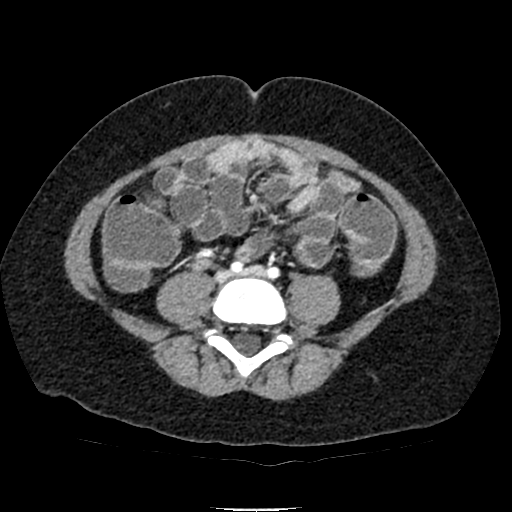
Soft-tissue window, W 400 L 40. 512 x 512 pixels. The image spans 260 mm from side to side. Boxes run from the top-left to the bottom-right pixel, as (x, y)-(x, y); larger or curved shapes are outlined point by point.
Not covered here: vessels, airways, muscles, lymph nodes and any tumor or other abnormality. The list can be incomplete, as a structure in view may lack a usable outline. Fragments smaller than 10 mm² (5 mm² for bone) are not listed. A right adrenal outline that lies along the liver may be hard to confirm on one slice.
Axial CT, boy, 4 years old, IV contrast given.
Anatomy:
- Large bowel: outline (125, 194) (138, 197) (145, 205) (155, 199) (162, 200) (163, 216) (180, 230) (180, 248) (176, 258) (169, 264) (154, 267) (146, 287) (133, 293) (113, 288) (102, 270) (104, 215) (111, 202); outline (361, 192) (379, 199) (393, 214) (397, 225) (397, 238) (388, 261) (377, 273) (364, 278) (356, 277) (350, 272) (348, 241) (338, 226) (339, 213) (344, 203) (351, 196)
- Small bowel: (142, 190)-(153, 202); outline (242, 137) (259, 138) (305, 154) (316, 161) (321, 176) (334, 169) (361, 183) (361, 189) (343, 199) (331, 239) (334, 252) (322, 266) (307, 267) (296, 260) (294, 245) (297, 239) (293, 235) (284, 235) (256, 259) (245, 261) (234, 256) (235, 250) (258, 230) (267, 226) (285, 228) (307, 211) (292, 214) (285, 199) (273, 203) (258, 193) (259, 185) (268, 176) (286, 172) (278, 162) (258, 160) (249, 164) (243, 181) (243, 197) (251, 222) (241, 235) (224, 232) (210, 241) (199, 241) (186, 226) (174, 220) (170, 200) (154, 190) (152, 181) (159, 168) (178, 166) (187, 158) (205, 154); (190, 258)-(218, 271)
- Bone: outline (210, 330) (215, 330) (212, 334) (213, 335) (217, 335) (225, 339) (238, 353) (247, 358) (253, 357) (270, 344) (278, 341) (279, 340) (277, 339) (277, 337) (281, 334) (289, 336) (291, 339) (291, 343) (287, 345) (288, 346) (284, 351) (275, 354) (263, 361) (246, 376) (244, 376) (239, 372) (237, 366) (225, 354) (215, 346) (208, 343) (207, 339) (209, 337) (205, 334); outline (238, 280) (260, 280) (269, 284) (281, 298) (285, 309) (284, 318) (272, 324) (230, 322) (221, 319) (214, 312) (214, 303) (220, 292) (229, 283)
- Body surface (skin): outline (208, 75) (230, 76) (251, 84) (284, 77) (306, 77) (348, 88) (380, 105) (402, 122) (447, 176) (485, 248) (495, 279) (500, 311) (499, 329) (489, 358) (469, 395) (450, 417) (418, 430) (334, 445) (220, 445) (185, 441) (102, 417) (50, 395) (36, 384) (20, 353) (1, 299) (1, 250) (53, 168) (98, 121) (144, 92) (178, 80)